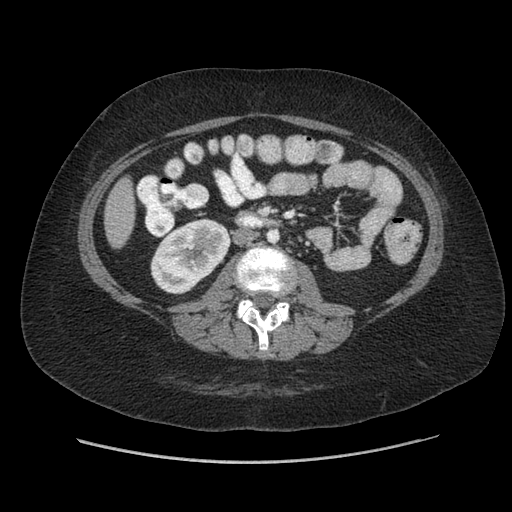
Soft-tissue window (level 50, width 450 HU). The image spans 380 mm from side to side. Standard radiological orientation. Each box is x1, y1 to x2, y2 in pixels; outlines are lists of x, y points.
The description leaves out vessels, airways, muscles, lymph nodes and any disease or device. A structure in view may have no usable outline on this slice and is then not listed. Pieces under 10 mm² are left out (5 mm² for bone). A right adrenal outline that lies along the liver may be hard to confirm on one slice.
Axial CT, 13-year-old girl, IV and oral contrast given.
Anatomy:
| Structure | Location |
|---|---|
| Liver | outline [128, 175, 131, 176, 133, 185, 135, 219, 128, 241, 124, 246, 117, 248, 109, 242, 106, 236, 103, 221, 104, 208, 108, 195, 116, 182, 123, 176] |
| Large bowel | outline [240, 133, 251, 137, 267, 133, 277, 138, 293, 133, 309, 134, 314, 139, 340, 143, 343, 153, 333, 164, 314, 160, 294, 166, 285, 159, 267, 163, 255, 154, 244, 156, 237, 149, 229, 155, 221, 150, 216, 154, 207, 152, 199, 163, 184, 163, 179, 182, 181, 185, 203, 184, 208, 193, 206, 204, 196, 209, 184, 206, 176, 210, 171, 215, 172, 226, 162, 236, 150, 232, 145, 223, 146, 208, 137, 196, 140, 179, 147, 174, 161, 174, 167, 160, 176, 157, 188, 142, 201, 143, 209, 138]; outline [395, 216, 409, 217, 415, 220, 422, 228, 422, 236, 419, 248, 412, 259, 404, 265, 397, 265, 392, 262, 388, 257, 384, 245, 384, 228, 388, 220] |
| Right kidney | outline [202, 219, 213, 220, 225, 228, 229, 236, 225, 253, 212, 270, 189, 289, 176, 293, 162, 289, 151, 272, 151, 262, 156, 250, 172, 231, 189, 222] |
| Small bowel | outline [235, 153, 241, 158, 251, 174, 262, 184, 267, 183, 272, 177, 280, 173, 313, 173, 317, 177, 317, 185, 307, 194, 264, 195, 259, 198, 247, 198, 240, 207, 232, 207, 223, 201, 214, 180, 213, 171, 215, 168, 219, 168, 229, 175, 230, 161]; outline [360, 159, 372, 166, 384, 166, 394, 172, 401, 182, 404, 195, 395, 212, 387, 217, 373, 239, 369, 264, 359, 269, 337, 271, 326, 265, 323, 253, 307, 240, 305, 232, 313, 227, 328, 226, 332, 231, 334, 248, 357, 246, 360, 243, 358, 224, 374, 201, 362, 189, 345, 185, 327, 189, 322, 183, 322, 175, 327, 168] |
| Duodenum | outline [241, 210, 248, 210, 259, 216, 271, 218, 279, 224, 267, 226, 260, 229, 241, 226, 236, 221, 236, 215] |
| Bone | outline [255, 248, 270, 248, 276, 250, 286, 259, 286, 269, 280, 269, 279, 272, 275, 272, 275, 277, 281, 284, 282, 283, 277, 291, 270, 289, 251, 290, 245, 286, 243, 281, 240, 281, 238, 265, 243, 257, 250, 250]; outline [246, 300, 251, 302, 252, 304, 250, 306, 258, 311, 259, 316, 263, 320, 271, 311, 277, 308, 276, 306, 279, 303, 286, 303, 288, 305, 286, 319, 283, 320, 273, 329, 267, 331, 266, 333, 268, 342, 266, 349, 260, 348, 259, 336, 255, 328, 245, 322, 239, 316, 239, 305, 242, 301] |
| Body surface (skin) | outline [200, 68, 313, 68, 347, 74, 388, 91, 431, 129, 475, 193, 503, 282, 503, 318, 491, 354, 478, 374, 399, 413, 348, 427, 286, 433, 200, 431, 136, 419, 76, 395, 36, 364, 22, 333, 22, 284, 36, 223, 58, 171, 88, 127, 117, 98, 155, 78] |